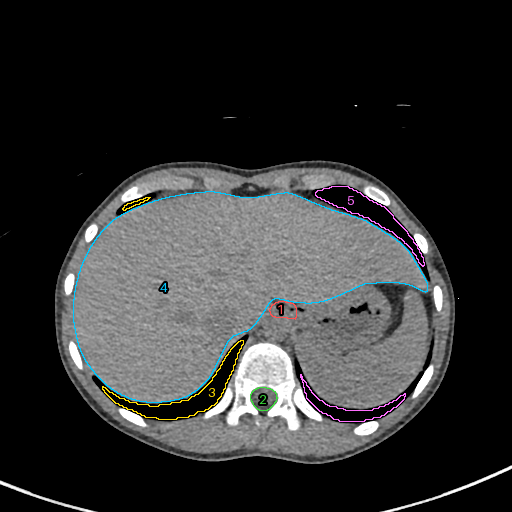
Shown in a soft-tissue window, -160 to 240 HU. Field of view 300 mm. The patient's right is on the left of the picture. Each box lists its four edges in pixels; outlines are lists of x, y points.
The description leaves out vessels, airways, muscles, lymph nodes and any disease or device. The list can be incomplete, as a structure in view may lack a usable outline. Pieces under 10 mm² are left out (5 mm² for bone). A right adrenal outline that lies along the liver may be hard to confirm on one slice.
Pediatric CT, axial slice, 14 y, female.
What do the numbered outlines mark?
1: esophagus
2: vertebral canal
3: right lung
4: liver
5: left lung
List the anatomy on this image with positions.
| Label | Position |
|---|---|
| Vertebral canal | outline (258, 387) (270, 388) (276, 393) (276, 401) (267, 410) (257, 409) (250, 399) (251, 392) |
| Right lung | outline (240, 340) (243, 340) (243, 344) (237, 354) (233, 370) (221, 396) (214, 405) (204, 411) (198, 411) (194, 415) (178, 417) (176, 419) (145, 417) (115, 403) (102, 389) (103, 386) (120, 398) (150, 406) (187, 400) (197, 394) (212, 379) (230, 349); outline (145, 197) (150, 197) (139, 204) (136, 204) (125, 210) (122, 209) (124, 205) (127, 203) |
| Left lung | outline (300, 374) (311, 391) (320, 400) (330, 406) (336, 406) (338, 408) (343, 408) (346, 410) (371, 410) (373, 408) (383, 406) (395, 400) (404, 393) (405, 396) (404, 399) (396, 407) (394, 407) (380, 417) (374, 417) (372, 419) (366, 419) (364, 421) (339, 421) (319, 411) (306, 398); outline (331, 186) (348, 186) (360, 192) (370, 200) (384, 206) (413, 239) (423, 257) (424, 265) (422, 266) (418, 262) (412, 250) (391, 231) (381, 227) (367, 217) (363, 217) (357, 213) (351, 213) (315, 195) (317, 190) |
| Esophagus | outline (278, 301) (290, 302) (295, 305) (295, 319) (286, 317) (275, 317) (270, 314) (269, 309) (271, 305) |
| Liver | outline (205, 191) (240, 197) (288, 192) (366, 220) (409, 251) (427, 282) (427, 291) (404, 283) (377, 282) (365, 283) (319, 302) (275, 298) (250, 329) (234, 335) (227, 342) (209, 378) (191, 394) (161, 402) (139, 401) (121, 395) (94, 373) (78, 346) (73, 299) (82, 262) (100, 232) (121, 214) (161, 198) |
| Spleen | outline (408, 290) (420, 293) (428, 324) (425, 355) (410, 384) (388, 401) (368, 408) (341, 406) (322, 398) (300, 367) (295, 352) (295, 335) (314, 349) (332, 355) (375, 346) (400, 325) |
| Stomach | outline (367, 285) (379, 289) (391, 309) (386, 325) (370, 342) (349, 351) (327, 352) (313, 346) (296, 329) (299, 305) (320, 305) |
| Bone | left=64, top=274, right=74, bottom=294; left=69, top=342, right=82, bottom=368; left=85, top=225, right=97, bottom=241; left=119, top=409, right=145, bottom=426; left=121, top=187, right=141, bottom=201; outline (228, 388) (231, 392) (231, 397) (227, 405) (218, 413) (206, 417) (206, 413) (221, 401); outline (266, 343) (280, 348) (291, 363) (294, 383) (291, 402) (298, 424) (295, 429) (290, 429) (287, 419) (283, 416) (268, 415) (277, 402) (278, 395) (267, 384) (259, 385) (250, 392) (249, 400) (257, 410) (256, 414) (244, 412) (238, 416) (237, 423) (230, 424) (228, 422) (229, 414) (236, 401) (236, 376) (244, 354) (250, 347); outline (298, 389) (301, 390) (303, 397) (307, 403) (319, 414) (321, 418) (319, 420) (309, 417) (295, 403) (294, 394); left=354, top=421, right=378, bottom=435; left=365, top=187, right=389, bottom=205; left=413, top=366, right=433, bottom=397; left=414, top=234, right=427, bottom=252; left=433, top=286, right=442, bottom=310 |
| Body surface (skin) | outline (308, 160) (347, 164) (375, 177) (400, 200) (435, 244) (451, 282) (455, 314) (447, 367) (429, 400) (410, 420) (379, 443) (344, 459) (324, 463) (302, 463) (273, 457) (219, 461) (189, 459) (148, 445) (107, 422) (71, 381) (56, 340) (54, 298) (58, 274) (70, 245) (87, 218) (122, 182) (150, 166) (201, 161) (238, 168) (263, 168) |